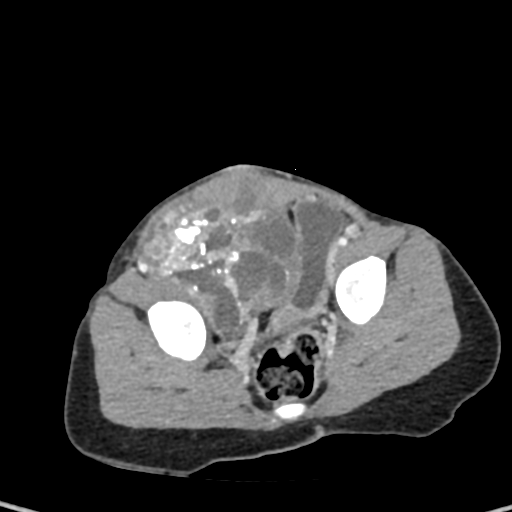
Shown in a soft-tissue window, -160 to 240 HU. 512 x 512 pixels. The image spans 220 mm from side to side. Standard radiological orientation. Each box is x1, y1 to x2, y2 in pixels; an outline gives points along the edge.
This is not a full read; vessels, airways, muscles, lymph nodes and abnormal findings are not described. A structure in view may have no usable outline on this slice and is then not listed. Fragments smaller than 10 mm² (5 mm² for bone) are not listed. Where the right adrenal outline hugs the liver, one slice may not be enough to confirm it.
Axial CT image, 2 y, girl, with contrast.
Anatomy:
- Large bowel: outline [303, 326, 310, 327, 319, 335, 323, 346, 322, 361, 313, 358, 306, 358, 295, 344, 285, 339, 285, 337, 290, 332, 296, 328]
- Bladder: outline [302, 198, 325, 200, 346, 216, 345, 227, 326, 261, 327, 297, 320, 311, 313, 317, 302, 315, 288, 305, 298, 249, 293, 206]
- Rectum: outline [276, 340, 295, 347, 305, 360, 317, 363, 319, 382, 310, 399, 268, 406, 259, 398, 253, 381, 254, 362, 260, 349, 266, 343]
- Uterus with cervix: outline [284, 307, 286, 307, 295, 314, 303, 317, 304, 319, 300, 323, 286, 331, 274, 331, 271, 325, 272, 320, 275, 314]
- Bone: outline [160, 301, 186, 303, 193, 307, 201, 316, 206, 332, 205, 343, 201, 352, 194, 359, 185, 360, 173, 356, 159, 345, 149, 322, 148, 310]; x1=276 y1=404 x2=303 y2=417; outline [370, 256, 377, 257, 385, 263, 385, 290, 382, 304, 377, 312, 366, 322, 359, 324, 353, 322, 342, 311, 336, 298, 335, 289, 341, 275, 349, 267]
- Body surface (skin): outline [236, 165, 274, 168, 328, 186, 375, 212, 425, 230, 457, 259, 494, 316, 500, 352, 488, 382, 442, 427, 418, 436, 334, 435, 289, 451, 220, 463, 188, 475, 123, 469, 91, 459, 76, 448, 68, 435, 64, 418, 70, 357, 80, 322, 115, 253, 140, 220, 166, 197, 203, 176]